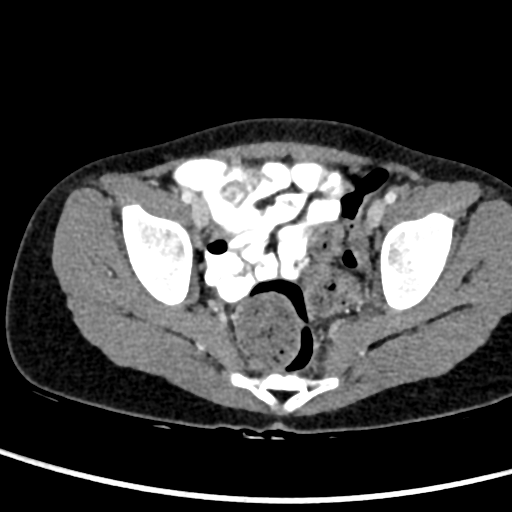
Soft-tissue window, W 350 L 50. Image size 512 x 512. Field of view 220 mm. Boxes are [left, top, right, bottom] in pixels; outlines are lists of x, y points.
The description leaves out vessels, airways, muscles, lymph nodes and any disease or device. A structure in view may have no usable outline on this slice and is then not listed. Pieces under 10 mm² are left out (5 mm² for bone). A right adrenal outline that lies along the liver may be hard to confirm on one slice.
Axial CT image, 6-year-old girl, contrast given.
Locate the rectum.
Outline 273,277 289,278 303,289 318,341 317,358 306,371 268,373 254,370 238,345 234,320 240,300 256,282.
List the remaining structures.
Small intestine: outline 193,158 211,158 231,166 252,168 267,162 280,162 289,167 316,163 341,173 346,184 336,197 337,217 320,224 310,234 307,241 309,260 297,278 288,275 263,277 254,281 234,302 224,300 205,281 203,252 214,230 212,215 200,193 172,178 180,164
Large intestine: outline 377,166 386,168 390,177 370,199 363,216 368,259 365,268 356,272 363,292 347,307 325,317 314,317 303,282 303,272 314,259 309,246 311,236 320,226 339,218 338,198 346,191 350,174
Bones: outline 135,204 150,215 177,223 188,235 192,250 188,290 177,304 167,304 154,297 132,267 123,234 122,211 125,206; outline 233,374 239,374 249,380 256,378 265,379 272,374 279,374 283,377 295,375 309,382 336,378 337,385 314,395 300,406 287,410 284,407 285,404 299,392 298,390 267,388 266,391 275,400 273,404 270,404 260,399 249,389 234,385 231,380; outline 431,213 440,213 453,221 451,241 442,270 429,291 417,303 404,309 394,308 387,302 382,286 382,245 388,233 398,224 418,220
Skin surface: outline 261,117 346,122 412,148 474,166 510,182 510,400 448,417 380,429 335,434 261,435 227,429 158,425 53,395 23,376 1,334 1,305 23,233 45,195 65,176 95,160 218,124